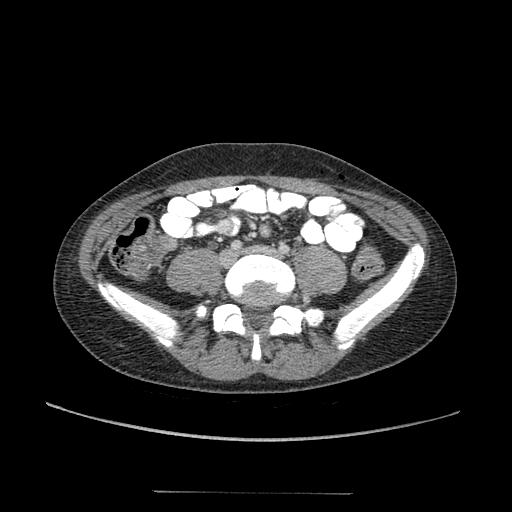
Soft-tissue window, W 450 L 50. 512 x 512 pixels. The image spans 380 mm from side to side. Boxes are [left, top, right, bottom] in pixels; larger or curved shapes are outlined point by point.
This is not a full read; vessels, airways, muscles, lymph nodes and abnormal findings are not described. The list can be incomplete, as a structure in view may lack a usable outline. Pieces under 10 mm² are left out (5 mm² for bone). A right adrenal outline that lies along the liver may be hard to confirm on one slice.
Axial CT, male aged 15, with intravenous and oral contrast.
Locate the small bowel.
Outline 241,183 260,184 310,197 338,198 367,222 367,230 356,248 345,254 325,243 309,243 303,238 299,228 308,217 307,209 291,210 276,216 271,213 248,214 242,210 228,210 226,203 214,204 202,209 192,223 213,223 224,216 236,214 242,220 237,236 209,234 184,239 156,267 152,267 154,233 170,198 195,190; [259, 223, 273, 238].
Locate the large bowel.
At [108, 212, 153, 278]; [349, 241, 386, 281].
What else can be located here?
Bone: outline 99,284 105,288 107,285 111,285 139,302 171,318 175,322 176,326 175,334 168,339 170,340 171,345 164,345 156,337 158,334 155,331 124,309 116,307 107,300 100,291; [197, 306, 206, 316]; [213, 304, 245, 334]; [225, 254, 294, 295]; [252, 334, 261, 359]; [269, 305, 322, 334]; outline 417,244 421,247 424,254 424,260 417,276 410,281 395,301 376,314 351,338 353,341 348,347 345,349 339,348 338,346 342,342 337,338 335,332 340,320 379,291 390,280 411,249
Body surface (skin): outline 222,142 276,142 313,148 363,170 423,207 442,231 455,265 455,297 439,332 420,350 394,365 341,383 289,393 205,393 164,387 123,375 89,353 66,326 54,296 56,259 67,232 91,204 147,166 181,150